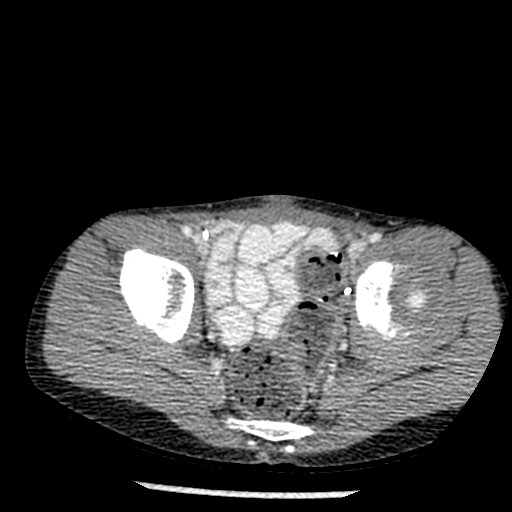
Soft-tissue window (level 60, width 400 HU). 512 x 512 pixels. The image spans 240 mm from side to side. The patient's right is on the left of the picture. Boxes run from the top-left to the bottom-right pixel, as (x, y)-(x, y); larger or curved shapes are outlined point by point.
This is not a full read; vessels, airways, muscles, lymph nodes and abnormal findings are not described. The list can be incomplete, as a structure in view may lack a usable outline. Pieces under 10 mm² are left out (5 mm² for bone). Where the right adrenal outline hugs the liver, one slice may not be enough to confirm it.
Axial CT, male aged 6, with intravenous and oral contrast.
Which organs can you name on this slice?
Small intestine, large intestine, rectum and left femoral head.
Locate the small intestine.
Outline (206, 216) (249, 219) (259, 223) (288, 217) (313, 227) (333, 228) (346, 241) (347, 245) (341, 248) (307, 249) (297, 258) (295, 279) (299, 298) (284, 321) (280, 344) (256, 338) (223, 346) (205, 311) (203, 284) (211, 238) (199, 219).
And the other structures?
Large intestine: outline (328, 250) (339, 250) (345, 255) (348, 282) (341, 336) (315, 389) (300, 362) (285, 347) (284, 330) (292, 309) (302, 298) (297, 278) (301, 257) (308, 252)
Rectum: outline (256, 341) (280, 348) (305, 374) (310, 385) (311, 399) (308, 407) (297, 418) (250, 416) (241, 412) (232, 402) (226, 383) (229, 355) (236, 348)
Left femoral head: (402, 286)-(429, 310)
Other bones: outline (138, 248) (181, 264) (192, 277) (194, 294) (189, 323) (181, 338) (172, 343) (162, 339) (145, 325) (136, 323) (121, 293) (120, 274) (124, 255); outline (229, 416) (238, 420) (246, 421) (263, 420) (270, 422) (289, 422) (299, 426) (308, 427) (313, 433) (304, 435) (297, 439) (267, 439) (244, 429) (235, 430) (225, 427) (224, 421); (248, 441)-(254, 445); (286, 446)-(292, 451); (355, 261)-(398, 339)
Skin surface: outline (266, 194) (303, 196) (428, 220) (466, 239) (496, 268) (507, 288) (508, 302) (495, 345) (471, 393) (434, 438) (399, 455) (338, 467) (304, 468) (208, 461) (170, 453) (124, 437) (64, 407) (36, 384) (25, 356) (30, 313) (51, 266) (87, 227) (104, 216) (132, 208) (195, 204)